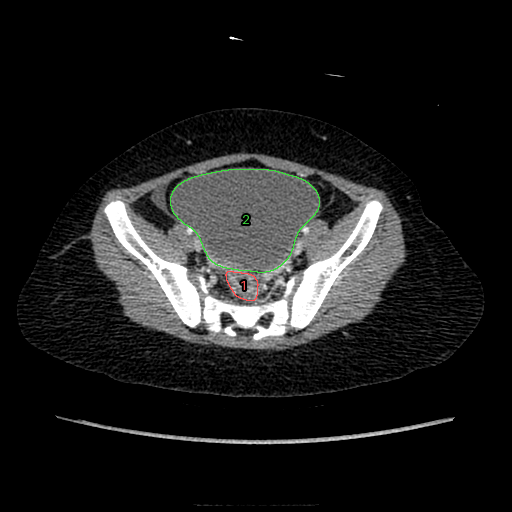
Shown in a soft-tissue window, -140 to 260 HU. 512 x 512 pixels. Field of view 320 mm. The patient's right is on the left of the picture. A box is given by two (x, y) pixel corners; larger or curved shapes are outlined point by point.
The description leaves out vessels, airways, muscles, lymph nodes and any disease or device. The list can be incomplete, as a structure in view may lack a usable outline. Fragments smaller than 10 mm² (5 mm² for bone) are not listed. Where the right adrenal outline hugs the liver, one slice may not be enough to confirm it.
Axial CT image, female, 7 years old, with intravenous contrast.
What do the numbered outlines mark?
1: large bowel
2: bladder
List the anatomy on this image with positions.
| Label | Position |
|---|---|
| Bladder | outline (228, 169) (275, 170) (305, 180) (318, 194) (317, 211) (297, 233) (288, 258) (273, 270) (257, 272) (215, 264) (206, 255) (197, 234) (172, 211) (170, 196) (178, 184) (194, 176); area 44.2 cm² |
| Large bowel | (225, 271)-(258, 300); area 2.9 cm² |
| Bone | outline (116, 201) (123, 203) (137, 234) (158, 257) (167, 262) (177, 263) (186, 269) (186, 278) (199, 296) (201, 315) (200, 320) (194, 326) (186, 324) (180, 318) (152, 272) (117, 238) (104, 210) (108, 204); (199, 277)-(207, 293); outline (207, 296) (226, 304) (247, 307) (262, 307) (284, 299) (287, 302) (288, 314) (285, 323) (282, 324) (285, 327) (284, 331) (280, 335) (267, 335) (257, 340) (254, 339) (254, 334) (259, 331) (257, 326) (264, 329) (267, 329) (270, 326) (274, 319) (274, 313) (272, 311) (270, 313) (264, 312) (261, 314) (253, 325) (243, 326) (239, 324) (229, 312) (223, 310) (218, 315) (219, 330) (214, 331) (209, 329) (214, 323) (208, 323) (203, 316) (205, 307) (204, 299); (224, 327)-(235, 335); (285, 278)-(294, 296); outline (374, 200) (379, 202) (382, 208) (369, 241) (338, 274) (339, 277) (334, 280) (310, 321) (300, 328) (291, 325) (292, 300) (303, 280) (305, 270) (314, 263) (330, 258) (340, 249) (357, 225) (366, 205) |
| Body surface (skin) | outline (226, 108) (266, 108) (322, 120) (371, 146) (410, 179) (425, 212) (473, 270) (483, 291) (481, 317) (471, 334) (450, 357) (394, 381) (334, 393) (300, 397) (224, 397) (122, 383) (51, 357) (25, 338) (17, 319) (18, 298) (56, 218) (72, 195) (100, 168) (147, 136) (185, 118) |